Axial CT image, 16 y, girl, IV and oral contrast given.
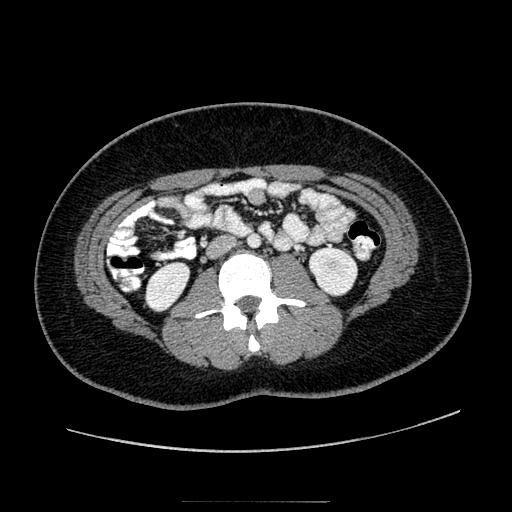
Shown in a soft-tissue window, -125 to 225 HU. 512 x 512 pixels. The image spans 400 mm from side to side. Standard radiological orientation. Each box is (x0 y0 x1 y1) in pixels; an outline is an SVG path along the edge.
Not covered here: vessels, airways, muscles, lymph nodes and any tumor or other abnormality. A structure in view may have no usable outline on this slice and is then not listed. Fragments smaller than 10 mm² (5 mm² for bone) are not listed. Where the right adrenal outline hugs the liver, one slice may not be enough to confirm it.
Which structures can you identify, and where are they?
[{"structure": "spinal canal", "location": ["(237 295 259 311)"]},
{"structure": "small intestine", "location": ["outline M248 178L293 182L336 196L355 216L338 244L328 241L317 245L296 243L287 251H279L257 231L236 237L218 228L181 227L174 213L164 211L160 215L172 221L171 225L147 216L137 220L134 227L137 254L107 250L115 228L141 206L168 195L182 198L206 184Z", "(150 237 197 260)"]},
{"structure": "large intestine", "location": ["(106 252 145 293)", "(347 219 381 261)"]},
{"structure": "right kidney", "location": ["(146 262 189 311)"]},
{"structure": "left kidney", "location": ["(309 248 357 296)"]},
{"structure": "bones", "location": ["(195 309 214 317)", "outline M238 254H251L266 263L270 273L269 286L276 297L301 300L305 304L303 306L279 304L276 307L278 320L275 323H266L259 328L255 317L260 311L258 307L262 299L251 294L243 295L233 304L245 316L246 327L242 329L236 326L226 330L223 326L224 315L222 311L225 298L219 288V275L223 264Z", "(248 336 260 351)"]},
{"structure": "skin surface", "location": ["outline M231 102L304 106L355 122L400 149L437 187L455 215L465 239L471 268V290L465 313L455 332L429 359L401 375L357 393L315 398L255 395L215 407L178 411L137 403L98 389L72 374L57 358L38 319L34 273L44 227L66 185L90 157L124 132L172 112Z"]}]